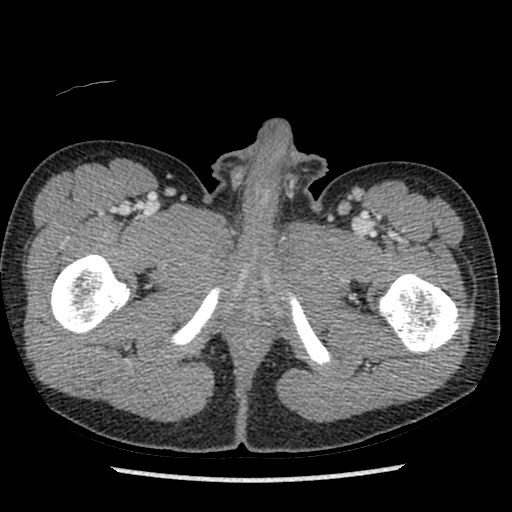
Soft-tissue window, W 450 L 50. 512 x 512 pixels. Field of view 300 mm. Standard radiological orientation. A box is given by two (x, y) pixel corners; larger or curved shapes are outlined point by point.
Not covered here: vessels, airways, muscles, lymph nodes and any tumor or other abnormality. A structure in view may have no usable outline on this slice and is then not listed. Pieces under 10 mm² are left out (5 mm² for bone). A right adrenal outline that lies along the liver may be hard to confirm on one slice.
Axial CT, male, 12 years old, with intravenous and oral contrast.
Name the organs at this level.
Upper right femur and upper left femur.
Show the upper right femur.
Outline (92, 255) (97, 255) (104, 260) (112, 275) (127, 286) (129, 295) (123, 306) (112, 309) (93, 326) (79, 331) (69, 329) (62, 325) (54, 314) (51, 302) (52, 289) (59, 275) (67, 267).
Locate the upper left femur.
Outline (406, 274) (441, 290) (456, 309) (457, 323) (451, 336) (433, 350) (418, 352) (411, 349) (393, 326) (382, 318) (378, 310) (378, 300) (388, 292) (398, 278).
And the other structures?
Remaining bones: outline (215, 288) (219, 289) (217, 295) (217, 303) (210, 316) (199, 331) (194, 337) (184, 344) (177, 344) (174, 342) (172, 340) (173, 336) (193, 317) (208, 294); outline (292, 297) (295, 298) (298, 302) (309, 326) (327, 351) (329, 356) (328, 361) (320, 364) (310, 357) (304, 343) (301, 340) (293, 320) (292, 305) (290, 303)
Body surface (skin): outline (271, 120) (286, 123) (297, 145) (321, 159) (331, 175) (377, 162) (416, 162) (445, 173) (467, 193) (487, 230) (499, 286) (499, 331) (474, 387) (453, 404) (400, 429) (354, 445) (307, 453) (255, 453) (237, 449) (189, 454) (145, 449) (91, 433) (57, 413) (37, 388) (22, 359) (1, 298) (1, 235) (28, 177) (43, 160) (61, 148) (90, 140) (118, 140) (165, 152) (206, 180) (222, 156) (248, 144)